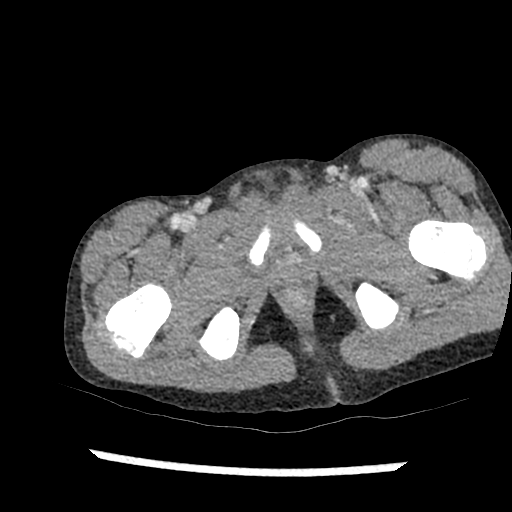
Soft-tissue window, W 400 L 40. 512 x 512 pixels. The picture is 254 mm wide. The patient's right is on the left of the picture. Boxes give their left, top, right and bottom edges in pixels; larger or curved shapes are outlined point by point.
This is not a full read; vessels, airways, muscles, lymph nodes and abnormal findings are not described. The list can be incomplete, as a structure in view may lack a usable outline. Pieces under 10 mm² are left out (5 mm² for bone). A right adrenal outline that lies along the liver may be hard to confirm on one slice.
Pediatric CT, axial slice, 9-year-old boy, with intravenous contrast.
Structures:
Rectum: outline (298, 285) (303, 285) (308, 289) (310, 295) (310, 304) (307, 311) (303, 315) (296, 316) (289, 313) (284, 307) (280, 297) (280, 291) (285, 287). The prostate is at outline (284, 252) (296, 252) (300, 254) (305, 261) (307, 272) (305, 277) (299, 283) (281, 284) (276, 282) (272, 277) (272, 266) (277, 257). Right proximal femur at outline (148, 284) (155, 284) (166, 292) (171, 303) (171, 309) (143, 353) (139, 357) (134, 357) (122, 350) (113, 341) (106, 328) (105, 320) (108, 311) (115, 303). Left proximal femur at outline (423, 220) (468, 223) (471, 226) (485, 244) (485, 264) (474, 278) (461, 279) (425, 265) (410, 255) (408, 234) (415, 224). The other bones are at outline (226, 307) (231, 308) (237, 314) (239, 321) (238, 340) (236, 349) (231, 356) (225, 359) (217, 359) (211, 356) (202, 347) (199, 341) (213, 318); outline (265, 228) (268, 230) (269, 233) (269, 241) (263, 255) (263, 260) (261, 263) (256, 265) (252, 262) (249, 254) (253, 245); left=295, top=222, right=321, bottom=251; outline (363, 283) (367, 283) (373, 286) (388, 296) (396, 303) (398, 307) (393, 320) (382, 328) (371, 327) (364, 319) (359, 308) (355, 293). The skin surface is at outline (389, 134) (427, 136) (461, 152) (479, 170) (510, 220) (510, 302) (487, 354) (455, 369) (398, 387) (366, 403) (249, 414) (189, 411) (132, 393) (97, 387) (75, 371) (64, 343) (67, 283) (78, 244) (99, 217) (135, 198) (200, 192) (248, 166) (279, 159) (331, 158) (359, 142).